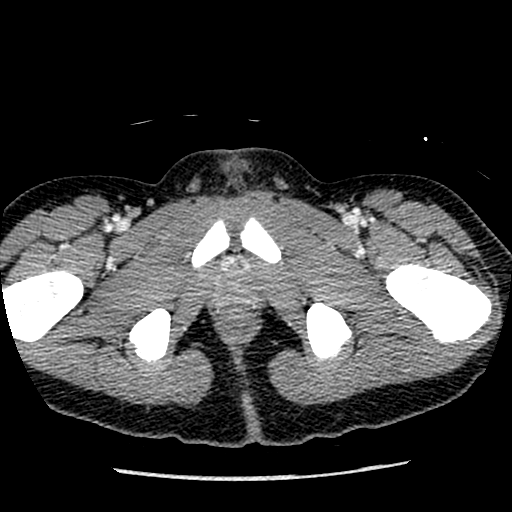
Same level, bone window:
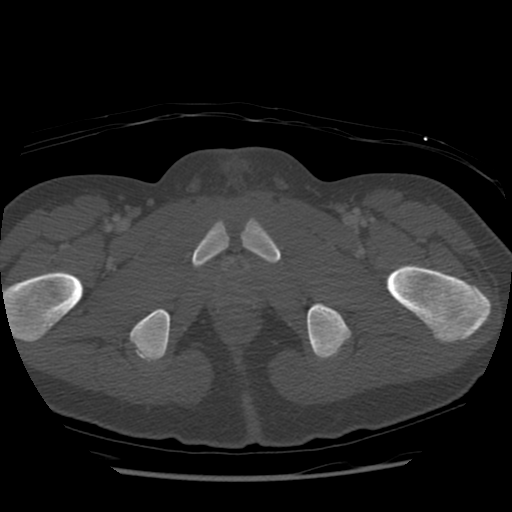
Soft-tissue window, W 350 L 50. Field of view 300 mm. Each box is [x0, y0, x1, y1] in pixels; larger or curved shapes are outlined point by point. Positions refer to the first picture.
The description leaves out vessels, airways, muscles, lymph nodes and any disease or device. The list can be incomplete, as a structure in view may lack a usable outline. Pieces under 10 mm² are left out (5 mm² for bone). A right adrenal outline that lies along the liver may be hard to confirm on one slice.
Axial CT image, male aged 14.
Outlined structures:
Upper right femur at outline 56,272 72,274 80,281 82,286 80,299 37,339 16,338 12,334 8,321 2,293 4,288 36,276; area 13.2 cm². The prostate gland is at [211, 254, 260, 311]; area 7.7 cm². The rectum is at [223, 310, 252, 336]; area 2.1 cm². Upper left femur at outline 410,265 435,270 475,286 489,302 490,309 485,320 461,341 447,344 438,341 431,329 387,288 389,274; area 17.5 cm². The remaining bones are at [129, 308, 170, 361]; outline 220,220 223,223 225,231 229,237 227,247 201,265 195,266 191,260 194,250 213,225; outline 251,218 253,218 261,226 280,251 281,256 276,262 269,262 242,245 240,234 244,230 246,223; [306, 303, 351, 359]. Body surface (skin): outline 247,147 283,152 323,180 366,174 410,174 429,178 461,197 510,248 510,298 499,333 485,367 462,395 442,407 386,427 291,446 231,448 131,437 63,415 47,403 23,362 1,303 1,215 7,206 29,188 56,178 105,175 152,181 194,152.